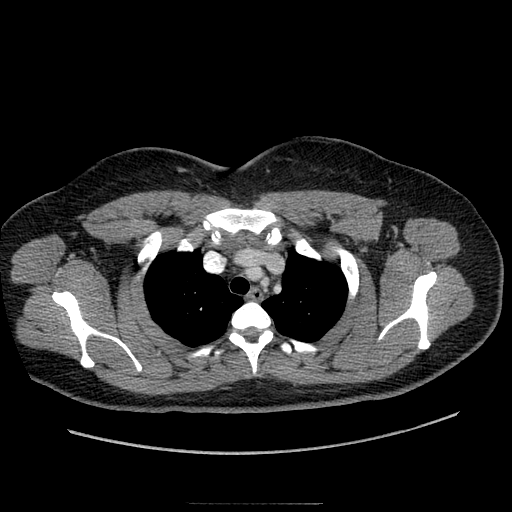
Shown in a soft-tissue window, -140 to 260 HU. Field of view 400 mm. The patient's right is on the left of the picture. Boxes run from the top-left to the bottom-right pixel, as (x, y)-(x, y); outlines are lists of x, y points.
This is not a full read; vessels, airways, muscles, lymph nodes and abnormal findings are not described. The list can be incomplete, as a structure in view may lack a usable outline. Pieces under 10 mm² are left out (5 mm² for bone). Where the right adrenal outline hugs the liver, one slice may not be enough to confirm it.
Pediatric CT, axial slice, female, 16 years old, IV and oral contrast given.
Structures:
- Right breast: outline (145, 147) (188, 154) (209, 164) (213, 173) (203, 181) (191, 185) (144, 189) (101, 200) (82, 201) (71, 195) (69, 186) (72, 181) (100, 160)
- Right lung: outline (194, 251) (199, 252) (204, 271) (218, 276) (228, 289) (235, 278) (246, 280) (249, 286) (244, 293) (236, 294) (242, 303) (231, 313) (225, 330) (218, 337) (206, 343) (187, 345) (154, 320) (146, 301) (144, 281) (150, 266) (159, 256) (178, 252) (191, 254)
- Spinal canal: outline (250, 327) (257, 328) (260, 331) (258, 337) (254, 339) (248, 339) (243, 336) (243, 331) (246, 328)
- Esophagus: outline (254, 287) (260, 288) (262, 292) (262, 298) (258, 301) (253, 300) (249, 297) (249, 292)
- Left breast: outline (314, 137) (360, 146) (373, 153) (377, 157) (377, 162) (364, 173) (343, 177) (279, 174) (261, 169) (258, 159) (268, 148) (289, 140)
- Left lung: outline (293, 252) (323, 264) (331, 264) (340, 271) (347, 284) (347, 295) (341, 314) (313, 341) (302, 341) (281, 333) (272, 316) (262, 306) (265, 300) (282, 291) (282, 276) (288, 257)
- Bones: outline (65, 291) (69, 292) (77, 300) (80, 315) (90, 327) (102, 334) (113, 336) (126, 345) (141, 366) (140, 370) (136, 368) (131, 357) (117, 342) (108, 337) (93, 333) (89, 334) (85, 340) (85, 350) (94, 364) (91, 367) (85, 367) (80, 362) (82, 358) (82, 346) (78, 337) (71, 328) (70, 319) (67, 314) (68, 313) (65, 308) (56, 303) (52, 297) (54, 292); outline (155, 232) (160, 233) (161, 239) (161, 244) (156, 255) (151, 260) (149, 257) (146, 257) (142, 260) (138, 260) (139, 253) (144, 246) (150, 241) (146, 241) (146, 239); (178, 239)-(193, 250); (197, 349)-(208, 355); outline (226, 208) (240, 210) (256, 209) (269, 211) (273, 214) (275, 221) (266, 225) (258, 233) (245, 228) (239, 229) (233, 233) (211, 224) (209, 229) (206, 229) (204, 227) (204, 221) (209, 214); (212, 231)-(219, 237); outline (267, 329) (272, 333) (272, 338) (260, 350) (257, 356) (256, 369) (254, 371) (252, 369) (251, 363) (246, 353) (239, 346) (233, 343) (229, 339) (229, 337) (230, 334) (235, 332) (239, 334) (247, 343) (256, 344) (258, 342) (259, 337); outline (250, 302) (256, 303) (268, 316) (269, 324) (267, 327) (263, 328) (250, 325) (243, 329) (239, 329) (233, 326) (232, 318) (235, 312) (245, 304); outline (274, 228) (277, 228) (279, 230) (281, 236) (281, 238) (275, 244) (273, 244) (266, 238) (268, 234) (272, 234) (272, 230); (282, 344)-(291, 352); (293, 341)-(313, 351); outline (302, 239) (305, 240) (308, 245) (320, 256) (318, 259) (315, 257) (299, 253) (296, 250) (298, 240); outline (337, 250) (343, 250) (349, 253) (355, 260) (358, 273) (358, 285) (357, 290) (353, 295) (351, 294) (348, 281) (341, 268) (342, 258) (337, 253); outline (430, 272) (434, 272) (436, 274) (436, 280) (426, 293) (426, 305) (428, 309) (426, 335) (429, 345) (424, 349) (418, 347) (421, 335) (420, 327) (418, 322) (412, 317) (400, 320) (391, 326) (379, 339) (379, 335) (383, 329) (389, 323) (397, 319) (410, 307) (413, 293) (413, 285) (418, 277)
- Skin surface: outline (300, 136) (338, 138) (358, 144) (438, 178) (473, 205) (493, 234) (503, 262) (499, 318) (478, 348) (434, 379) (399, 395) (344, 405) (264, 413) (147, 413) (106, 409) (77, 401) (32, 377) (14, 338) (1, 291) (1, 227) (19, 208) (61, 187) (97, 161) (131, 148) (169, 148) (222, 166) (236, 166) (279, 142)